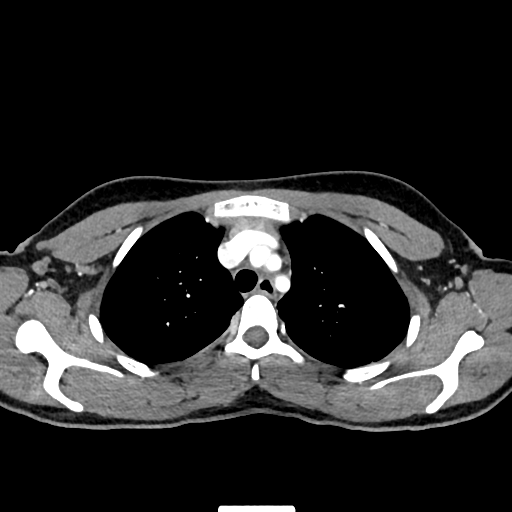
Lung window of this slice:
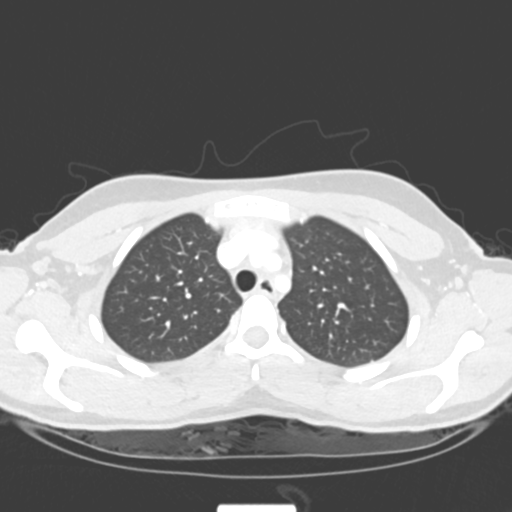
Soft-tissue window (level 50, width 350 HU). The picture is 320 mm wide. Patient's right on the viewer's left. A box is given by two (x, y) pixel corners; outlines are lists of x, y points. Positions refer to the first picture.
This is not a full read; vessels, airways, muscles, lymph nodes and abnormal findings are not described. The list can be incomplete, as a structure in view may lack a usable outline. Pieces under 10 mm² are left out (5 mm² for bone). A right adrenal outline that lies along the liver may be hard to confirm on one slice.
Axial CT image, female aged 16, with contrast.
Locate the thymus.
Outline (244, 219) (263, 219) (269, 221) (276, 229) (279, 235) (279, 239) (276, 239) (269, 233) (252, 228) (245, 228) (233, 237) (229, 238) (229, 231) (231, 227) (237, 221).
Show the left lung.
Outline (311, 216) (333, 220) (363, 238) (383, 261) (405, 297) (409, 310) (405, 334) (379, 359) (353, 367) (329, 363) (305, 351) (286, 330) (278, 303) (292, 286) (292, 258) (282, 229) (295, 222) (302, 224).
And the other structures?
- Right lung: outline (188, 212) (198, 214) (214, 230) (221, 231) (215, 257) (227, 271) (225, 284) (231, 297) (240, 305) (232, 313) (227, 326) (194, 353) (181, 359) (147, 363) (127, 353) (110, 338) (100, 317) (102, 300) (108, 284) (132, 247) (163, 222)
- Vertebral canal: (243, 326)-(268, 348)
- Esophagus: outline (264, 276) (272, 282) (275, 289) (276, 297) (273, 300) (271, 300) (265, 294) (252, 293) (260, 278)
- Bone: outline (30, 320) (36, 320) (42, 324) (54, 342) (64, 352) (77, 358) (107, 366) (118, 371) (121, 376) (84, 366) (70, 365) (66, 367) (59, 377) (58, 388) (68, 399) (76, 401) (82, 406) (80, 411) (69, 408) (50, 395) (43, 386) (49, 365) (46, 357) (38, 351) (24, 353) (16, 345) (15, 338) (18, 329) (22, 324); (89, 315)-(102, 342); outline (136, 228) (141, 228) (139, 236) (121, 260) (116, 265) (114, 265) (114, 259) (119, 249) (126, 238); outline (119, 355) (145, 365) (153, 374) (149, 376) (141, 376) (130, 371) (119, 362) (117, 357); (214, 195)-(288, 221); outline (254, 295) (262, 295) (270, 302) (276, 316) (276, 333) (278, 338) (281, 342) (294, 349) (300, 355) (301, 361) (295, 361) (288, 355) (279, 353) (269, 353) (257, 358) (249, 358) (241, 353) (226, 351) (226, 345) (236, 338) (243, 306) (245, 302) with a hole (254, 325) (261, 325) (269, 334) (268, 341) (258, 349) (250, 347) (241, 338) (242, 334) (250, 326); (252, 365)-(258, 379); outline (384, 362) (388, 362) (387, 366) (380, 373) (368, 379) (362, 380) (360, 382) (349, 381) (344, 377) (349, 370) (380, 364); outline (366, 229) (371, 231) (387, 250) (396, 266) (395, 271) (389, 266) (370, 243) (364, 231); outline (470, 330) (480, 336) (484, 342) (481, 347) (466, 353) (460, 359) (458, 362) (457, 387) (435, 411) (426, 411) (426, 408) (443, 390) (443, 382) (441, 378) (435, 374) (404, 377) (390, 381) (379, 388) (371, 388) (380, 381) (411, 372) (426, 370) (439, 365) (450, 356) (463, 334); (406, 315)-(419, 345)
- Body surface (skin): outline (335, 170) (376, 172) (409, 184) (486, 254) (510, 260) (509, 396) (467, 421) (414, 431) (362, 431) (265, 413) (160, 429) (77, 429) (51, 425) (1, 408) (1, 250) (18, 245) (89, 190) (118, 178) (153, 175) (196, 180) (244, 180)